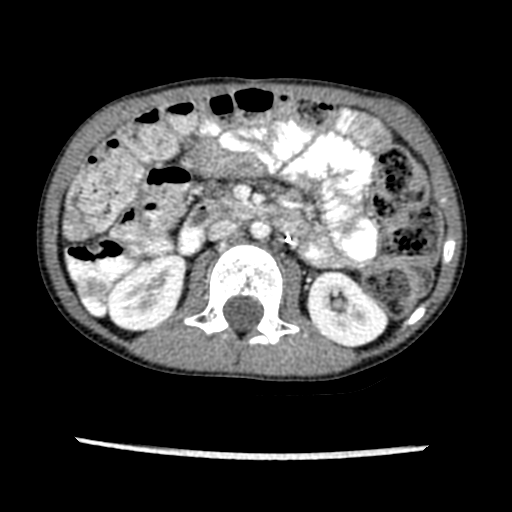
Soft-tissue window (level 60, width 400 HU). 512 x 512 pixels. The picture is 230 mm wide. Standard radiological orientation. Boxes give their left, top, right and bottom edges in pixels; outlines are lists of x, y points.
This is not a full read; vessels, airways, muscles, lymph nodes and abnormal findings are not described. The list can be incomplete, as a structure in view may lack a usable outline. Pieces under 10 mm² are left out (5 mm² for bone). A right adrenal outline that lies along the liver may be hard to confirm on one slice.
Transverse CT slice, 6 y, male, IV and oral contrast given.
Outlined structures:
Spinal canal: outline (237, 296) (250, 296) (255, 299) (261, 307) (261, 317) (252, 327) (248, 329) (235, 329) (229, 324) (224, 314) (224, 308) (226, 303) (231, 298)
Pancreas: left=224, top=198, right=256, bottom=218
Duodenum: outline (205, 198) (219, 200) (230, 215) (228, 217) (218, 217) (214, 219) (207, 227) (201, 247) (190, 256) (182, 256) (178, 253) (177, 249) (178, 234) (190, 211); outline (273, 207) (280, 207) (298, 214) (307, 223) (306, 232) (300, 236) (285, 235) (279, 233) (261, 217) (261, 213) (263, 210)
Small intestine: outline (341, 107) (379, 120) (391, 137) (374, 153) (373, 176) (364, 196) (377, 225) (380, 251) (360, 267) (315, 267) (296, 253) (292, 242) (305, 237) (310, 225) (321, 217) (318, 206) (297, 187) (273, 178) (202, 178) (181, 162) (184, 140) (198, 130) (204, 119) (222, 130) (229, 130) (256, 126) (287, 115) (307, 126) (327, 131) (336, 123)
Large intestine: outline (243, 87) (265, 88) (332, 103) (336, 107) (334, 121) (329, 128) (320, 129) (285, 112) (258, 123) (223, 128) (212, 118) (203, 116) (198, 126) (179, 140) (180, 150) (171, 160) (189, 169) (194, 176) (185, 199) (185, 212) (170, 230) (173, 249) (141, 258) (108, 289) (104, 315) (92, 315) (67, 268) (62, 241) (64, 203) (77, 169) (109, 135) (155, 106); outline (391, 145) (407, 149) (421, 164) (427, 175) (430, 200) (443, 220) (443, 240) (434, 266) (431, 289) (407, 316) (398, 320) (361, 284) (365, 268) (383, 252) (382, 232) (367, 197) (376, 172) (376, 155)
Right kidney: outline (165, 255) (177, 255) (185, 261) (183, 286) (172, 312) (162, 322) (146, 330) (129, 330) (116, 325) (110, 318) (107, 306) (111, 289) (140, 264)
Left kidney: outline (326, 272) (346, 275) (383, 310) (386, 325) (376, 338) (362, 345) (342, 345) (328, 339) (314, 325) (308, 310) (308, 295) (315, 279)
Skeleton: outline (244, 245) (261, 249) (275, 262) (282, 283) (277, 317) (299, 329) (295, 333) (281, 335) (273, 344) (249, 342) (253, 337) (263, 334) (257, 326) (264, 314) (261, 302) (249, 294) (240, 292) (225, 301) (222, 313) (228, 325) (221, 331) (206, 333) (201, 328) (184, 322) (188, 317) (201, 314) (207, 307) (210, 276) (222, 254); left=407, top=307, right=424, bottom=323; left=444, top=240, right=454, bottom=261
Outer skin contour: outline (195, 78) (229, 78) (247, 83) (279, 78) (338, 82) (393, 95) (423, 118) (441, 146) (457, 181) (465, 211) (467, 243) (463, 270) (451, 299) (436, 320) (409, 346) (373, 367) (328, 381) (271, 382) (185, 376) (155, 371) (128, 361) (94, 343) (63, 316) (44, 284) (36, 245) (40, 199) (54, 161) (73, 132) (109, 102) (145, 88)